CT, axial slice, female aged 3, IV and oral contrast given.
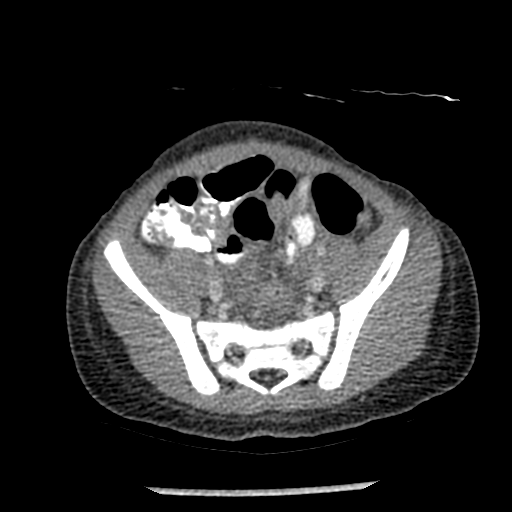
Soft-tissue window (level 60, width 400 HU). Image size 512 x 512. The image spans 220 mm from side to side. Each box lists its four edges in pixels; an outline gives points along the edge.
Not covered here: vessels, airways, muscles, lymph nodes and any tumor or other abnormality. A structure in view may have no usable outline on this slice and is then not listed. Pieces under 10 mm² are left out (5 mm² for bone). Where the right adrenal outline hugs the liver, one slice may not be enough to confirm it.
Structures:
| Structure | Location |
|---|---|
| Small intestine | outline (259, 152) (273, 158) (275, 167) (260, 187) (240, 197) (227, 214) (229, 228) (247, 245) (245, 259) (229, 265) (201, 251) (173, 248) (168, 228) (155, 202) (157, 192) (176, 176) (208, 173); left=284, top=174, right=316, bottom=265 |
| Large intestine | left=139, top=204, right=167, bottom=247; outline (281, 166) (290, 168) (296, 174) (298, 182) (283, 211) (279, 233) (272, 243) (265, 245) (251, 243) (233, 229) (230, 223) (230, 215) (241, 200) (258, 192) (273, 171); outline (324, 171) (334, 172) (349, 181) (365, 198) (369, 206) (370, 216) (367, 224) (352, 235) (345, 237) (330, 235) (320, 227) (316, 220) (309, 198) (309, 183) (314, 174) |
| Bones | outline (114, 240) (119, 242) (126, 261) (146, 289) (166, 309) (190, 318) (198, 350) (218, 384) (217, 391) (203, 394) (192, 385) (175, 340) (160, 315) (132, 291) (113, 270) (104, 250); outline (327, 312) (333, 316) (334, 328) (325, 355) (314, 351) (312, 343) (303, 337) (288, 347) (296, 359) (313, 356) (320, 363) (307, 376) (274, 394) (263, 394) (235, 378) (223, 375) (218, 370) (220, 364) (225, 362) (237, 368) (244, 362) (249, 351) (243, 345) (230, 342) (223, 349) (221, 359) (212, 361) (196, 326) (199, 321) (224, 322) (271, 331) with a hole (258, 367) (280, 367) (288, 376) (268, 392) (248, 376) (251, 370); outline (405, 228) (408, 231) (408, 242) (404, 257) (391, 283) (368, 311) (353, 345) (342, 381) (332, 389) (320, 387) (320, 377) (336, 346) (340, 306) (353, 299) (367, 286) (396, 236) |
| Skin surface | outline (231, 120) (276, 122) (307, 132) (354, 164) (406, 189) (453, 230) (469, 259) (479, 304) (477, 350) (470, 369) (460, 382) (405, 413) (349, 430) (309, 438) (259, 438) (234, 442) (194, 437) (126, 419) (106, 409) (89, 393) (72, 357) (66, 323) (67, 281) (78, 246) (119, 195) (164, 150) (200, 128) |